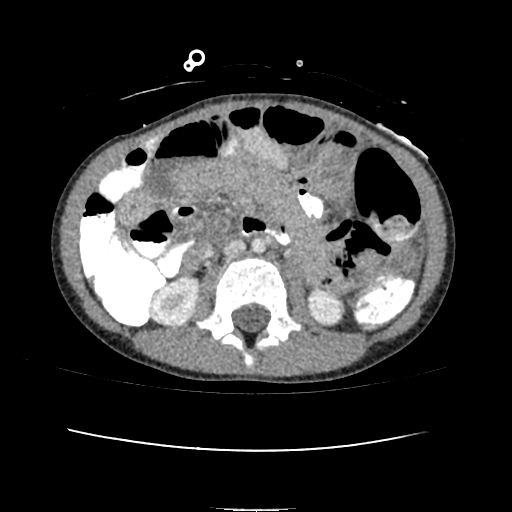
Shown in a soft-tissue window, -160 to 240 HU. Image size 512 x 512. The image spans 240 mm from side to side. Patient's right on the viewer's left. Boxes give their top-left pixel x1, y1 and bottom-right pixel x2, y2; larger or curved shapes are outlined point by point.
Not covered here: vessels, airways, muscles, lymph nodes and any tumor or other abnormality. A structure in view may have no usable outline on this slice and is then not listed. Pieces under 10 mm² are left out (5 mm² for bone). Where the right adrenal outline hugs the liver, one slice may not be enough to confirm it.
Pediatric CT, axial slice, 3 y, girl, with intravenous contrast.
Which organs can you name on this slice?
Small bowel, large bowel, right kidney and left kidney.
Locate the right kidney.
Outline [183, 277, 194, 277, 198, 280, 197, 298, 193, 314, 181, 325, 169, 326, 157, 322, 149, 313, 152, 298, 162, 287].
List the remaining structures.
- Small bowel: outline [266, 103, 285, 104, 315, 114, 356, 133, 363, 140, 351, 170, 353, 210, 384, 240, 407, 242, 413, 247, 415, 261, 408, 270, 380, 273, 361, 287, 339, 294, 309, 287, 298, 258, 268, 234, 240, 236, 212, 246, 203, 253, 193, 273, 170, 278, 132, 245, 118, 223, 117, 204, 98, 187, 101, 179, 129, 150, 165, 130, 195, 118] with a hole [296, 185, 302, 185, 324, 199, 326, 213, 320, 221, 306, 219, 294, 192] with a hole [349, 214, 354, 219, 350, 234, 335, 244, 324, 242, 322, 234]
- Large bowel: outline [93, 191, 100, 192, 115, 205, 116, 223, 128, 243, 150, 260, 165, 278, 165, 283, 151, 296, 147, 320, 141, 325, 123, 323, 113, 317, 86, 279, 79, 251, 79, 223, 84, 200]; outline [299, 186, 319, 196, 323, 200, 324, 213, 320, 219, 312, 221, 304, 213, 296, 193, 296, 188]; outline [346, 216, 349, 216, 352, 219, 352, 226, 349, 233, 336, 242, 326, 241, 323, 238, 324, 235]; outline [367, 146, 379, 146, 389, 151, 419, 190, 422, 219, 418, 229, 410, 237, 398, 241, 386, 239, 362, 218, 354, 207, 354, 165, 358, 154]; outline [384, 274, 391, 274, 411, 280, 414, 283, 411, 297, 402, 310, 388, 322, 373, 329, 365, 329, 354, 318, 352, 301, 360, 291]
- Left kidney: outline [314, 290, 323, 290, 333, 294, 342, 301, 344, 306, 344, 313, 339, 322, 328, 326, 321, 324, 313, 317, 308, 308, 307, 299, 310, 293]
- Bone: outline [246, 259, 263, 260, 276, 268, 285, 290, 287, 315, 300, 327, 291, 329, 287, 338, 283, 341, 279, 339, 276, 345, 258, 345, 269, 335, 267, 327, 271, 313, 263, 304, 255, 301, 242, 304, 231, 312, 233, 329, 230, 333, 241, 341, 241, 349, 231, 343, 223, 343, 221, 337, 216, 339, 210, 329, 198, 324, 213, 314, 217, 285, 228, 267, 234, 262]
- Body surface (skin): outline [228, 94, 295, 95, 336, 104, 404, 137, 430, 163, 445, 192, 453, 219, 453, 268, 437, 311, 425, 328, 399, 351, 359, 373, 328, 382, 280, 385, 249, 381, 195, 381, 159, 371, 117, 352, 95, 336, 67, 304, 54, 272, 51, 236, 58, 202, 76, 169, 93, 151, 113, 138, 202, 100]